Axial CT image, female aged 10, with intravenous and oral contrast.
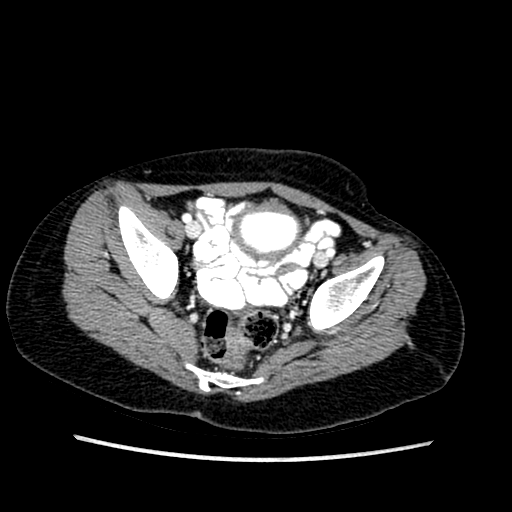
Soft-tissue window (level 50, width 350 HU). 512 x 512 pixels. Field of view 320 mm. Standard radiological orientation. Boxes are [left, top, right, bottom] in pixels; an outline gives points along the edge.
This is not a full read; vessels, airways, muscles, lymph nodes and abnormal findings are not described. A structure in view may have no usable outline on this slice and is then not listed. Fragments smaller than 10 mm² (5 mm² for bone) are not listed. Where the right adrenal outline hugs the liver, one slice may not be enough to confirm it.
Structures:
Small intestine at outline 200,197 221,198 227,205 251,202 237,213 231,231 244,252 263,260 281,258 289,253 307,229 321,218 339,224 341,232 334,238 334,245 314,250 305,282 291,294 285,305 258,307 247,304 240,310 213,306 198,296 197,276 192,263 192,245 204,227 187,208 186,202. Rectum at outline 212,309 225,310 236,321 252,310 268,311 278,321 279,328 275,339 265,350 255,350 244,368 230,369 221,366 206,357 201,348 204,319. Urinary bladder: outline 262,203 272,203 287,208 295,215 301,228 301,235 295,245 285,253 275,257 261,257 250,253 239,244 234,234 234,225 238,215 244,209. Bones: outline 122,206 128,208 151,234 172,251 177,259 176,284 166,298 159,298 148,288 129,258 119,226 119,210; outline 186,364 190,364 205,372 219,372 222,374 225,373 243,380 250,380 256,378 263,379 259,383 249,383 246,385 236,385 232,387 222,387 212,381 208,381 207,386 209,390 205,391 200,387 200,379 198,376 192,370 189,369 186,366; outline 377,256 383,258 383,266 361,303 347,317 336,324 327,328 316,329 312,323 311,307 318,289 329,279 354,270. Skin surface: outline 239,146 306,150 339,162 358,177 381,213 413,232 434,251 455,287 464,318 464,343 459,362 440,389 355,423 311,433 259,435 217,429 181,415 128,411 57,381 24,358 8,318 8,286 28,239 58,203 86,184 138,162 188,151.